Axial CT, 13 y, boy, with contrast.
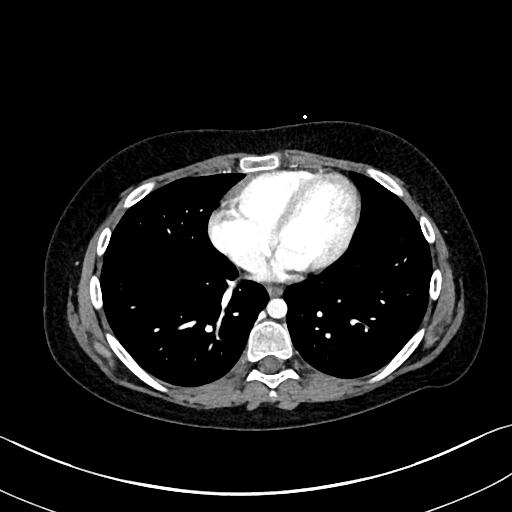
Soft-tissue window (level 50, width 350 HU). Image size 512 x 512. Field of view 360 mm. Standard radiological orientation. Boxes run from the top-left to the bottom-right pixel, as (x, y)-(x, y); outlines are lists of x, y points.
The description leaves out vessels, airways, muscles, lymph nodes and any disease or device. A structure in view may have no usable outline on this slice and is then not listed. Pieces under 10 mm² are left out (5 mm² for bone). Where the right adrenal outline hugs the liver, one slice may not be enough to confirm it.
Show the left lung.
Outline (354, 174) (375, 181) (407, 207) (427, 243) (431, 274) (425, 311) (402, 347) (373, 371) (355, 377) (339, 377) (313, 366) (296, 348) (286, 321) (288, 304) (284, 293) (294, 284) (312, 280) (325, 272) (350, 248) (362, 216) (362, 192) with a hole (319, 309) (324, 314) (320, 318) (315, 315) with a hole (351, 317) (366, 323) (371, 329) (366, 333) (362, 324) (351, 326); area 86.2 cm².
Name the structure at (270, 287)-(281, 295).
Esophagus.
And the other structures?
- Vertebral canal: outline (269, 355) (274, 355) (279, 359) (279, 368) (275, 372) (265, 373) (261, 369) (261, 362) (266, 356)
- Right lung: outline (231, 172) (240, 173) (243, 177) (212, 212) (208, 236) (212, 244) (234, 264) (240, 276) (261, 284) (269, 299) (257, 316) (239, 359) (226, 374) (200, 386) (175, 386) (141, 367) (110, 329) (103, 311) (99, 278) (103, 255) (124, 212) (153, 190) (184, 176) with a hole (232, 281) (235, 285) (226, 298) (224, 295); area 119.8 cm²
- Heart: outline (282, 170) (337, 173) (354, 186) (359, 199) (359, 216) (346, 248) (321, 271) (295, 282) (273, 281) (244, 269) (214, 246) (208, 234) (214, 210) (235, 185) (253, 173); area 65.7 cm²
- Bone: outline (93, 277) (97, 279) (101, 292) (101, 305) (99, 307) (96, 307) (92, 303) (90, 297) (90, 281); outline (106, 228) (110, 232) (109, 240) (103, 252) (99, 254) (97, 251) (98, 240) (100, 234); outline (108, 334) (119, 343) (145, 373) (164, 389) (157, 389) (136, 375) (118, 357) (112, 349) (106, 336); outline (145, 184) (152, 185) (149, 191) (133, 204) (126, 206) (124, 204) (127, 197) (134, 190); outline (265, 156) (276, 157) (277, 164) (269, 169) (258, 169) (253, 171) (244, 170) (240, 164) (241, 161) (245, 158); outline (264, 322) (273, 322) (275, 324) (278, 324) (286, 331) (289, 340) (289, 346) (291, 349) (291, 353) (288, 357) (283, 359) (272, 353) (269, 353) (255, 361) (248, 358) (251, 332) (257, 325); outline (254, 370) (266, 375) (273, 375) (285, 370) (292, 370) (297, 375) (297, 377) (287, 377) (272, 388) (263, 381) (258, 379) (249, 380) (248, 376); (270, 391)-(275, 396); outline (369, 170) (374, 170) (388, 176) (399, 187) (401, 190) (401, 194) (397, 194) (384, 186) (369, 173); outline (421, 330) (423, 330) (423, 335) (411, 353) (388, 374) (381, 378) (374, 379) (386, 368) (406, 344); outline (423, 217) (429, 222) (433, 230) (434, 238) (432, 241) (429, 241) (422, 231) (420, 220); outline (437, 270) (441, 275) (441, 286) (437, 297) (433, 298) (430, 294) (430, 282) (434, 272)
- Body surface (skin): outline (328, 120) (380, 128) (413, 145) (441, 173) (471, 227) (485, 267) (487, 311) (477, 354) (457, 380) (440, 387) (421, 389) (334, 421) (288, 429) (238, 431) (183, 425) (134, 413) (89, 392) (59, 366) (50, 351) (44, 330) (46, 254) (65, 208) (99, 166) (124, 148) (159, 134) (199, 129) (258, 130)